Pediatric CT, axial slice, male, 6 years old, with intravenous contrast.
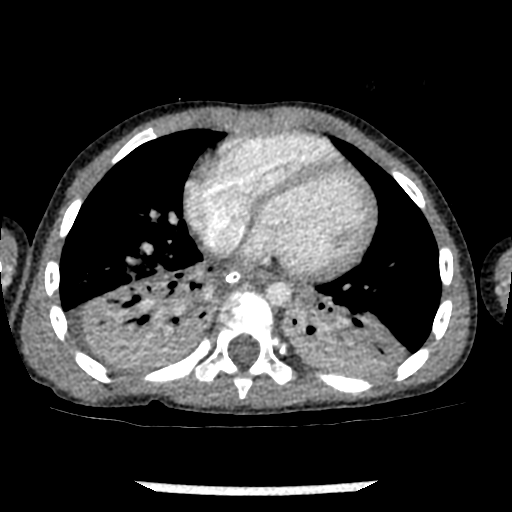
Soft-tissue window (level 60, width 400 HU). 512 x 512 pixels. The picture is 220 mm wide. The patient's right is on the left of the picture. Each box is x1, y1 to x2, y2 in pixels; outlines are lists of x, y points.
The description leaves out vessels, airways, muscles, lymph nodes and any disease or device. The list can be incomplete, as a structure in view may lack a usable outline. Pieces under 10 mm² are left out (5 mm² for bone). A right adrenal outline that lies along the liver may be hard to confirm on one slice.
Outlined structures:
Spinal canal at x1=227 y1=336 x2=260 y2=365. Right lung: outline [185, 130, 210, 130, 222, 135, 193, 162, 183, 182, 181, 216, 173, 208, 167, 211, 167, 222, 176, 231, 181, 220, 185, 223, 200, 259, 170, 269, 159, 259, 171, 260, 174, 257, 170, 247, 173, 241, 166, 239, 168, 246, 162, 251, 143, 239, 135, 255, 126, 253, 123, 257, 126, 276, 123, 283, 64, 308, 60, 298, 62, 251, 90, 193, 113, 167, 139, 146] with a hole [150, 207, 155, 207, 162, 214, 157, 224, 136, 213, 146, 213]; 25.9 cm². Left lung: outline [336, 141, 350, 144, 389, 175, 419, 209, 433, 235, 441, 290, 431, 328, 415, 350, 410, 350, 369, 309, 353, 310, 337, 302, 333, 295, 319, 290, 320, 286, 337, 280, 364, 263, 380, 215, 376, 191, 336, 146]; 20.4 cm². Heart: outline [284, 130, 308, 131, 325, 139, 362, 176, 375, 198, 376, 220, 362, 255, 349, 268, 324, 281, 301, 281, 252, 263, 211, 255, 200, 246, 185, 218, 184, 193, 188, 178, 209, 150, 236, 136]; 41.7 cm². The esophagus is at x1=221 y1=264 x2=252 y2=283. Bones at x1=44 y1=262 x2=59 y2=293; x1=50 y1=307 x2=66 y2=337; x1=60 y1=201 x2=79 y2=235; x1=76 y1=353 x2=106 y2=381; outline [147, 129, 152, 130, 154, 133, 154, 136, 151, 139, 144, 141, 121, 158, 114, 160, 117, 153, 133, 137]; outline [245, 292, 259, 296, 269, 308, 271, 348, 276, 358, 291, 371, 291, 377, 287, 381, 279, 383, 265, 372, 251, 371, 259, 355, 260, 345, 249, 333, 236, 335, 227, 345, 227, 354, 235, 366, 233, 372, 219, 371, 209, 381, 199, 379, 194, 371, 166, 381, 151, 381, 147, 378, 152, 372, 187, 357, 202, 342, 207, 341, 209, 349, 200, 360, 203, 362, 214, 351, 219, 334, 233, 316, 232, 296]; x1=235 y1=378 x2=251 y2=396; x1=322 y1=374 x2=368 y2=392; x1=394 y1=173 x2=424 y2=205; x1=398 y1=350 x2=427 y2=379; x1=433 y1=301 x2=451 y2=337; x1=440 y1=249 x2=453 y2=283. The skin surface is at outline [191, 100, 247, 105, 294, 100, 348, 112, 394, 142, 427, 173, 474, 252, 481, 254, 510, 240, 510, 303, 479, 323, 465, 360, 444, 383, 421, 395, 369, 407, 237, 417, 192, 413, 159, 404, 114, 409, 87, 407, 67, 401, 36, 379, 22, 358, 8, 317, 1, 307, 4, 303, 0, 282, 1, 225, 27, 227, 37, 222, 76, 157, 115, 126, 151, 108].